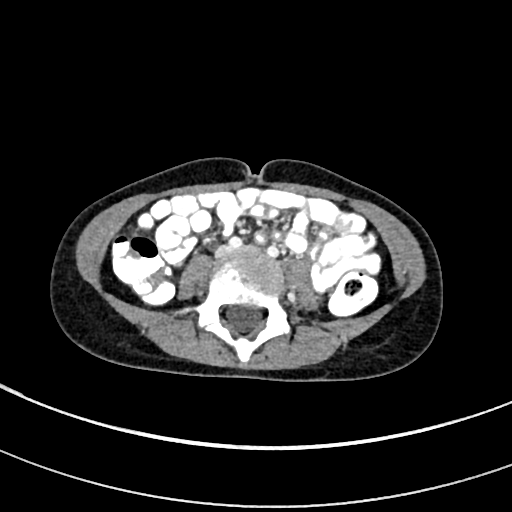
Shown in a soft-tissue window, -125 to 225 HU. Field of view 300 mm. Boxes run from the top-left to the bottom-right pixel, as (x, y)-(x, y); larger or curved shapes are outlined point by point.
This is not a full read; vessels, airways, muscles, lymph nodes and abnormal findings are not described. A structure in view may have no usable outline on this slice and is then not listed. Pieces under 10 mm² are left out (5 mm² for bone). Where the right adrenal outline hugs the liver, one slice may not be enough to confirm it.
Pediatric CT, axial slice, girl aged 9, contrast given.
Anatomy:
| Structure | Location |
|---|---|
| Large bowel | outline (161, 198) (168, 199) (171, 208) (154, 227) (152, 233) (162, 257) (171, 269) (176, 291) (167, 303) (150, 305) (116, 276) (112, 266) (112, 243) (117, 235) (128, 233) (142, 213); outline (350, 270) (359, 270) (371, 275) (377, 281) (378, 293) (371, 303) (352, 315) (346, 317) (337, 316) (330, 312) (327, 307) (327, 303) (339, 280) |
| Small bowel | outline (244, 187) (323, 198) (342, 210) (362, 216) (366, 229) (377, 235) (375, 251) (381, 255) (378, 274) (350, 268) (336, 281) (326, 300) (318, 301) (312, 282) (311, 262) (306, 254) (295, 252) (277, 241) (258, 245) (252, 239) (258, 229) (275, 228) (286, 232) (295, 215) (292, 210) (285, 210) (268, 221) (241, 217) (227, 236) (212, 228) (197, 241) (181, 267) (169, 264) (155, 232) (172, 211) (171, 197) |
| Bone | outline (226, 265) (238, 273) (240, 281) (245, 286) (250, 286) (264, 295) (275, 297) (285, 314) (289, 328) (286, 332) (262, 342) (245, 361) (239, 357) (232, 344) (199, 322) (198, 307) (208, 297) (213, 279) with a hole (248, 300) (268, 309) (266, 326) (251, 342) (243, 338) (233, 340) (219, 322) (218, 308) (225, 303) |
| Body surface (skin) | outline (214, 157) (232, 158) (254, 168) (281, 159) (309, 162) (381, 194) (410, 214) (429, 236) (442, 276) (441, 317) (426, 349) (408, 365) (378, 377) (348, 381) (273, 381) (137, 369) (101, 359) (74, 343) (58, 324) (50, 299) (54, 257) (72, 221) (98, 199) (132, 182) (185, 162) |